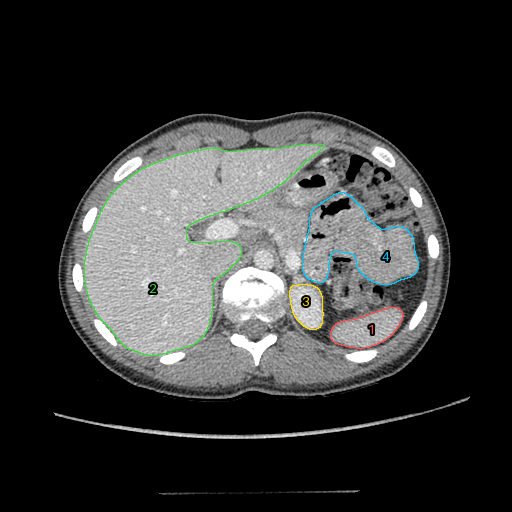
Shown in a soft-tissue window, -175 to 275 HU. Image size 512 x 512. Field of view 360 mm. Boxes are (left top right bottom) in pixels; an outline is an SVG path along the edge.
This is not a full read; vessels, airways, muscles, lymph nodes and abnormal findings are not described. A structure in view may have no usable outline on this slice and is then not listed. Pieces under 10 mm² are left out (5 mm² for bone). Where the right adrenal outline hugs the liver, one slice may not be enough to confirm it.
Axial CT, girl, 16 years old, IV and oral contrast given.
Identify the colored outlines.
1: spleen
2: liver
3: left kidney
4: small intestine
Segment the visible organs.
[{"structure": "liver", "location": ["outline M300 144H323L324 147L264 195L200 219L186 228L189 241H232L241 247L239 259L213 283L211 317L204 335L192 345L157 355L143 354L122 345L92 307L84 280L88 241L110 194L138 170L178 154L213 147L235 151Z"]},
{"structure": "gallbladder", "location": ["(191 226 204 238)"]},
{"structure": "spinal canal", "location": ["(244 318 265 338)"]},
{"structure": "pancreas", "location": ["outline M274 206L288 212L298 211L306 213L307 218L299 251L293 245L284 231L276 223L254 217L256 214L266 208Z"]},
{"structure": "stomach", "location": ["(273 168 339 209)"]},
{"structure": "left kidney", "location": ["(289 284 323 329)"]},
{"structure": "small intestine", "location": ["outline M338 192L351 196L381 229L403 226L409 231L418 261L413 275L391 284L376 283L358 270L352 254L334 251L329 259L325 281L317 282L305 276L302 258L310 212Z"]},
{"structure": "large intestine", "location": ["outline M349 150L379 162L397 178L407 192L420 223L421 229L418 232L411 230L401 221L378 224L370 218L359 200L347 188L342 177L329 165L332 158Z", "(330 254 389 309)"]},
{"structure": "spleen", "location": ["(330 307 403 348)"]},
{"structure": "skeleton", "location": ["(72 265 83 290)", "outline M92 208H95L97 210L96 216L91 227L85 231L82 227V223L84 217Z", "outline M96 320H99L111 332L115 339V344H111L97 330L94 324Z", "outline M133 158H139L141 160V163L123 178L115 180L114 175L118 169L127 161Z", "(160 352 183 364)", "(222 267 283 308)", "outline M235 334L244 336L251 342H258L266 336L272 334L275 336V341L262 352L259 362L256 364L254 362L253 356L246 349L236 346L232 343L230 338Z", "(242 313 249 319)", "(258 315 267 321)", "(347 350 375 362)", "outline M377 146L387 150L391 154L394 160L393 166L391 167L385 164L373 155V150Z", "(410 188 421 206)", "outline M422 302H424L427 306L425 312L420 321L413 328H410V321L417 308Z", "(428 236 439 257)"]},
{"structure": "outer skin contour", "location": ["outline M295 112L333 114L368 128L396 147L427 184L441 213L449 242L447 291L429 338L411 361L393 375L365 387L320 397L252 391L228 399L203 401L164 395L125 381L103 365L84 344L71 325L60 296V255L83 195L120 152L178 118L219 114L261 120Z"]}]